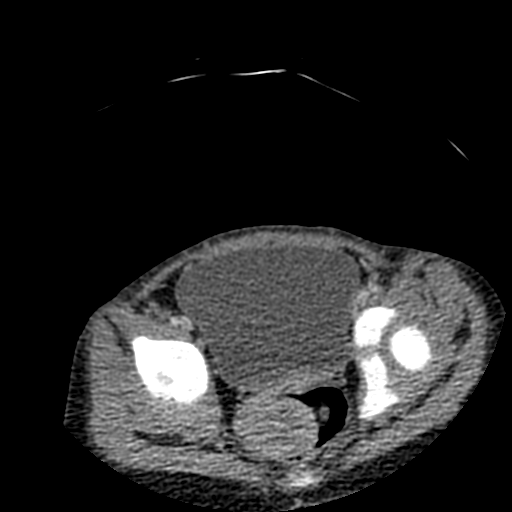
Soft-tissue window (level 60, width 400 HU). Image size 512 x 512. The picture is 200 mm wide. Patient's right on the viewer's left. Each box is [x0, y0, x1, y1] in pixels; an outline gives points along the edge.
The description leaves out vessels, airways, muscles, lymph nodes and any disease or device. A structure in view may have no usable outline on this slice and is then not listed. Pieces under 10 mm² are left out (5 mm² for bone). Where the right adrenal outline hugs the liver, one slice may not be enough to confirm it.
Pediatric CT, axial slice, 3-year-old girl, IV and oral contrast given.
Anatomy:
Urinary bladder at outline 268,240 326,244 347,252 354,259 358,278 346,331 345,360 335,371 298,381 262,388 233,387 220,375 202,335 180,307 176,286 181,274 198,260 225,248. The rectum is at outline 320,379 342,385 351,399 351,427 342,443 322,457 296,463 275,463 249,456 233,432 233,408 237,399 248,392. The left proximal femur is at [390, 327, 430, 369]. Other bones at outline 141,336 151,340 182,341 196,348 206,366 207,388 205,391 188,403 176,401 169,390 166,394 164,391 154,391 149,388 138,372 132,343 135,338; [354, 307, 394, 346]; outline 376,355 380,357 385,366 385,374 388,382 384,387 388,389 391,394 395,395 397,400 394,403 387,405 382,411 371,415 368,418 360,417 361,414 367,412 366,410 362,411 361,407 365,403 364,399 368,394 365,377 366,373 361,363 364,360 370,361. The skin surface is at outline 262,224 327,226 377,242 454,258 474,268 493,287 501,304 501,323 487,364 465,402 418,453 390,473 312,510 232,511 210,507 209,510 200,510 121,473 93,453 72,432 66,419 70,366 80,334 90,317 135,278 205,238.